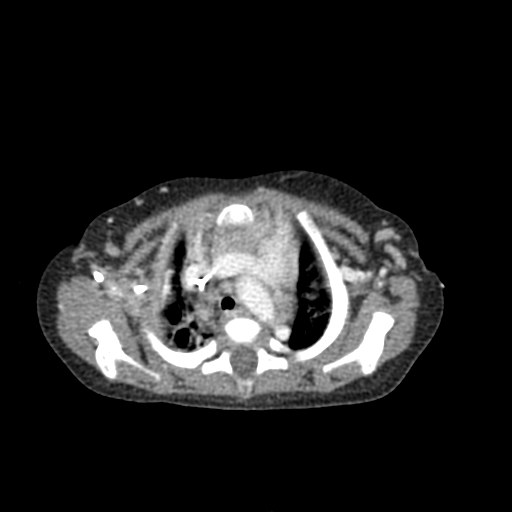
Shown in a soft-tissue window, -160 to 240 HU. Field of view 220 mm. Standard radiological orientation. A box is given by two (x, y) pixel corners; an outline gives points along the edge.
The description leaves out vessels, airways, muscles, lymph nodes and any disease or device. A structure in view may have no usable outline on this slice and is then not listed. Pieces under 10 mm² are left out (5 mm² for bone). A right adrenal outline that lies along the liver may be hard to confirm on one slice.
Transverse CT slice, male under 2 years old, with intravenous contrast.
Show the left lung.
Outline (323, 291) (329, 301) (325, 310) (327, 313) (327, 320) (323, 330) (319, 336) (310, 344) (298, 349) (292, 348) (288, 342) (300, 302) (302, 300) (314, 302) (320, 297); (299, 249)-(319, 289); area 3.7 cm².
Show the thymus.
Outline (258, 223) (272, 224) (273, 233) (272, 235) (261, 236) (259, 241) (259, 248) (256, 252) (253, 253) (243, 250) (225, 249) (219, 252) (213, 259) (211, 259) (214, 243) (219, 233) (223, 231) (242, 230) (253, 224); area 2.3 cm².
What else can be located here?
Right lung: (176, 246)-(183, 260)
Vertebral canal: (230, 346)-(257, 376)
Esophagus: (234, 308)-(246, 316)
Bone: outline (102, 320) (107, 320) (109, 322) (111, 329) (117, 337) (122, 351) (140, 366) (122, 359) (116, 359) (114, 361) (116, 371) (115, 375) (113, 377) (109, 377) (104, 373) (98, 364) (95, 356) (95, 351) (98, 347) (98, 341) (96, 338) (90, 335) (88, 331) (94, 324); outline (149, 332) (152, 333) (164, 346) (176, 352) (195, 352) (205, 347) (212, 341) (215, 342) (215, 351) (211, 355) (203, 359) (195, 367) (190, 368) (177, 366) (163, 358) (152, 346) (152, 343) (148, 337); (202, 352)-(231, 373); (217, 204)-(252, 224); (225, 318)-(259, 341); (256, 349)-(287, 373); (270, 338)-(286, 350); outline (301, 212) (305, 212) (310, 225) (319, 233) (333, 263) (341, 271) (342, 283) (347, 294) (346, 315) (339, 333) (334, 340) (318, 354) (303, 360) (299, 359) (297, 354) (318, 342) (328, 327) (332, 315) (333, 297) (328, 273) (322, 257) (311, 236) (298, 218) (298, 214); outline (379, 311) (388, 314) (393, 319) (393, 323) (385, 333) (383, 348) (374, 368) (370, 372) (364, 373) (361, 364) (357, 360) (353, 360) (324, 371) (324, 366) (339, 360) (355, 350) (360, 345) (374, 313)
Body surface (skin): outline (290, 169) (318, 172) (339, 179) (401, 219) (412, 232) (422, 256) (440, 282) (443, 306) (438, 326) (409, 371) (393, 389) (376, 399) (349, 405) (226, 410) (109, 397) (87, 387) (67, 368) (40, 326) (38, 285) (51, 259) (94, 219) (144, 190) (175, 178) (236, 177)